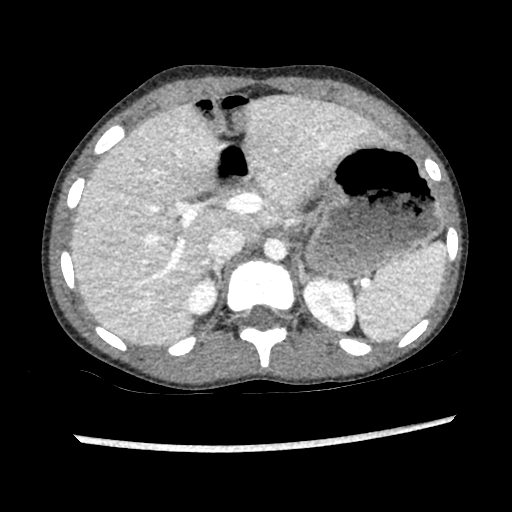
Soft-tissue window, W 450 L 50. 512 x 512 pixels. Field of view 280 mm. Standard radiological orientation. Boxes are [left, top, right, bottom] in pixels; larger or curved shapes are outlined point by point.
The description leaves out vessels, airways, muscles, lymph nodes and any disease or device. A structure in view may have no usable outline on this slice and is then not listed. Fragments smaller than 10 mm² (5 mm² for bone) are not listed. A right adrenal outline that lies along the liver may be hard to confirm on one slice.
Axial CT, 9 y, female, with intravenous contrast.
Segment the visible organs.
Spinal canal: [245, 303, 280, 330]. Liver at outline 274,96 306,97 337,104 389,132 406,148 368,142 348,149 334,161 295,210 268,228 252,244 236,227 216,229 207,243 208,267 185,296 191,326 179,340 162,347 144,346 104,327 82,298 72,256 76,213 97,164 123,138 149,119 175,106 188,105 215,134 217,152 205,188 189,201 177,200 174,203 179,220 187,225 201,211 209,208 241,215 257,214 265,202 252,178 248,153 248,106 254,100. The spleen is at outline 434,240 444,244 446,263 441,284 431,305 414,325 398,337 386,342 372,341 363,331 358,318 357,294 371,284 382,266. Stomach: outline 365,144 398,148 414,158 437,198 442,230 420,247 394,257 365,276 337,279 315,273 306,265 304,252 326,208 330,170 344,153. Duodenum: [211, 142, 250, 189]. The large intestine is at [191, 92, 251, 136]. Right adrenal gland at [204, 264, 221, 289]. Left adrenal gland: [297, 258, 310, 285]. The right kidney is at [187, 277, 217, 314]. Left kidney: [303, 279, 355, 331]. Bones: [60, 252, 74, 288]; [67, 178, 84, 208]; outline 116,125 123,130 124,136 108,150 101,153 97,153 95,151 95,145 98,140 107,130 112,126; outline 97,327 102,327 117,336 124,343 126,348 124,350 121,350 110,345 98,335 96,331; [168, 337, 195, 356]; outline 260,260 279,265 287,271 292,283 293,301 291,305 286,309 280,309 272,308 264,303 257,303 249,309 238,311 232,309 228,304 227,295 233,271 239,265; outline 276,327 281,329 283,328 286,332 286,335 281,341 275,343 270,348 268,364 265,367 263,367 260,363 260,357 256,347 251,342 242,339 240,337 240,334 246,328 254,328 259,331 266,331; [339, 338, 370, 355]; outline 424,319 428,321 428,324 424,331 413,341 400,347 400,340 414,326; [425, 159, 440, 180]; [446, 228, 458, 259]. Skin surface at outline 194,64 240,67 313,64 341,68 376,86 436,143 453,172 461,194 467,224 467,257 461,289 451,315 418,352 390,369 354,381 317,385 254,381 188,391 151,383 113,367 85,351 66,333 50,305 41,263 44,221 56,179 78,143 115,104 154,75 173,67.